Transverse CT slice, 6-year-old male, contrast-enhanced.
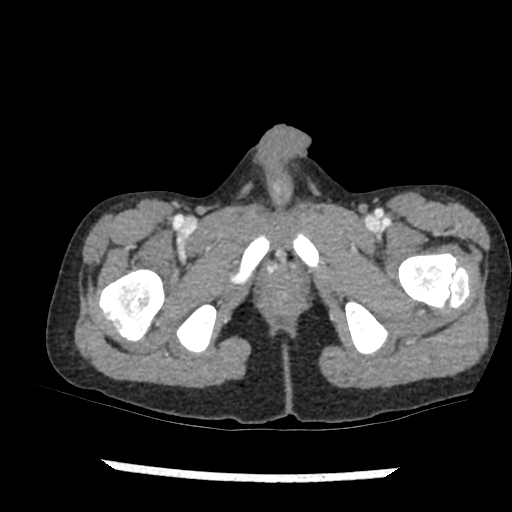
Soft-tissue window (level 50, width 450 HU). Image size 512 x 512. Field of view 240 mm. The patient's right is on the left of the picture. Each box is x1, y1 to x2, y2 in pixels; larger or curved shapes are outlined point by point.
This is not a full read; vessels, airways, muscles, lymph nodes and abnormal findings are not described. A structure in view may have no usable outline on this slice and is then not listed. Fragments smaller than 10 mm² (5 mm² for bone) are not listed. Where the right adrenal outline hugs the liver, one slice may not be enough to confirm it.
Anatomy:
| Organ or tissue | Where |
|---|---|
| Right proximal femur | outline [139, 269, 152, 270, 160, 277, 163, 304, 144, 333, 137, 340, 131, 341, 124, 338, 108, 320, 100, 308, 99, 297, 103, 289, 110, 283] |
| Left proximal femur | outline [440, 253, 452, 255, 457, 264, 465, 269, 469, 277, 469, 294, 465, 301, 455, 308, 437, 307, 419, 301, 409, 295, 400, 283, 398, 270, 404, 260, 412, 256] |
| Other bones | x1=177 y1=304 x2=216 y2=352; outline [260, 236, 263, 236, 269, 242, 269, 247, 267, 251, 251, 271, 249, 276, 243, 282, 234, 282, 232, 278, 240, 270, 241, 260, 244, 251, 255, 239]; x1=293 y1=234 x2=318 y2=266; x1=345 y1=302 x2=387 y2=353 |
| Skin surface | outline [279, 126, 299, 130, 306, 137, 318, 164, 338, 182, 353, 190, 446, 185, 468, 192, 488, 208, 510, 242, 510, 301, 491, 353, 474, 385, 452, 399, 358, 421, 307, 423, 281, 420, 242, 424, 165, 415, 66, 381, 49, 357, 46, 324, 64, 254, 85, 216, 100, 203, 127, 193, 166, 191, 200, 195, 209, 192, 262, 136] |